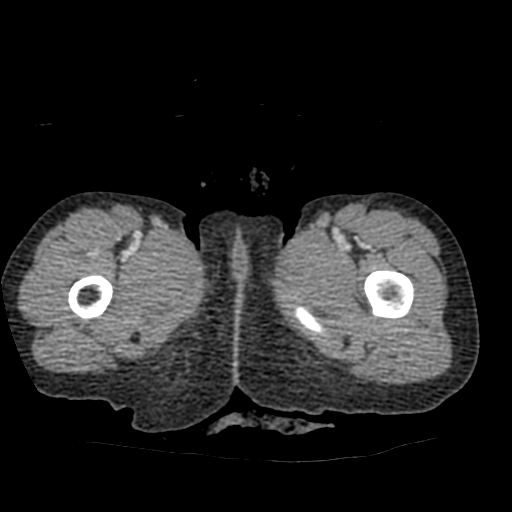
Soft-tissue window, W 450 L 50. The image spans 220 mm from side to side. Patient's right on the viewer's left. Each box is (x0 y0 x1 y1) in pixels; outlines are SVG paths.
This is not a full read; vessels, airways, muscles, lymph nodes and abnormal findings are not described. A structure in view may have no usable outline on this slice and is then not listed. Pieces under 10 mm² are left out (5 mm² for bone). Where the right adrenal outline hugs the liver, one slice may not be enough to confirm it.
Axial CT image, 4 y, female, IV and oral contrast given.
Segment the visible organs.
- Right proximal femur: outline M94 275L101 276L109 282L112 288V295L101 315L97 317L83 318L75 314L70 308L68 303V292L72 285L79 279Z; 2.8 cm²
- Left proximal femur: outline M378 270H390L401 273L411 282L413 294L412 300L403 317H382L375 315L372 311L371 302L364 289V282L371 273Z; 3.6 cm²
- Other bones: (296 307 321 331)
- Skin surface: outline M93 191L154 198L171 205L192 221L224 210L259 212L290 220L314 200L338 194L387 192L413 198L430 208L446 224L465 259L479 330L473 370L454 394L425 411L335 414L290 432L245 424L212 430L149 432L138 427L118 409L104 403L50 395L36 384L16 344L1 303V267L30 227L49 208L70 196Z